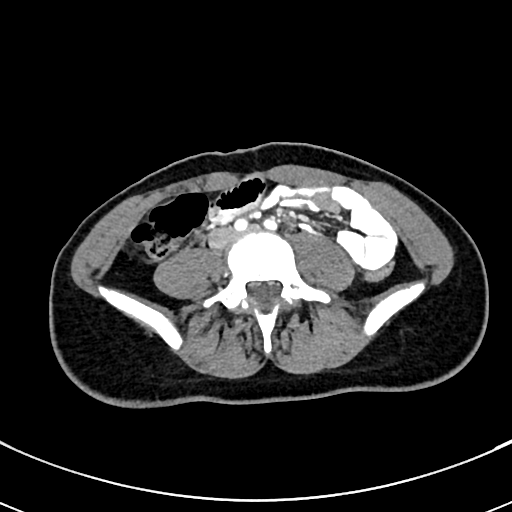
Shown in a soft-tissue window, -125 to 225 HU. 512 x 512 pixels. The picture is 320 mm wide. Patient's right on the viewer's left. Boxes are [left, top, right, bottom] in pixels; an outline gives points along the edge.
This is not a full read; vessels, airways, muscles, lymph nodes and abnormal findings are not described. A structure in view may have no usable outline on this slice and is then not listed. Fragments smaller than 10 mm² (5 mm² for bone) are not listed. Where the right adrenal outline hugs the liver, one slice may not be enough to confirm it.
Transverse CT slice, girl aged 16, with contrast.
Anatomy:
[{"structure": "small bowel", "location": ["outline 250,176 262,176 287,187 341,185 353,189 394,229 397,246 393,256 376,269 365,269 357,264 336,242 336,234 339,230 364,237 366,234 350,226 351,213 343,207 336,214 275,205 267,211 254,209 228,225 209,221 210,199 206,193 226,189", "[298, 222, 324, 236]"]},
{"structure": "large bowel", "location": ["outline 187,192 202,192 207,195 208,210 204,221 194,233 184,239 177,251 162,261 150,262 140,249 130,243 132,230 153,206 166,198", "outline 393,259 395,260 394,267 392,272 387,277 375,282 369,282 363,277 363,274 366,271 377,270"]},
{"structure": "bone", "location": ["outline 101,287 109,291 123,294 159,312 167,319 179,335 181,339 179,346 176,349 172,347 154,327 109,302 101,294 99,290", "outline 260,232 273,234 284,240 291,248 295,268 302,281 327,294 329,301 307,300 300,297 292,298 289,302 281,295 283,284 279,280 252,280 245,284 244,300 247,307 244,308 240,301 235,307 229,308 219,299 206,307 204,302 226,288 233,277 228,265 228,254 232,246 247,234", "outline 276,306 277,311 275,315 274,324 270,332 271,348 267,352 264,349 264,338 255,310 259,314 267,315 270,314", "outline 416,284 422,284 423,288 414,298 394,312 373,333 368,334 365,331 364,327 368,316 378,304 393,293 407,288 408,289"]},
{"structure": "body surface (skin)", "location": ["outline 271,142 315,144 374,164 424,192 464,228 483,260 489,292 485,333 472,358 453,376 422,389 353,391 296,401 246,405 201,401 134,409 104,403 81,390 60,366 48,326 52,270 59,252 74,231 110,198 168,164 204,152 225,152"]}]